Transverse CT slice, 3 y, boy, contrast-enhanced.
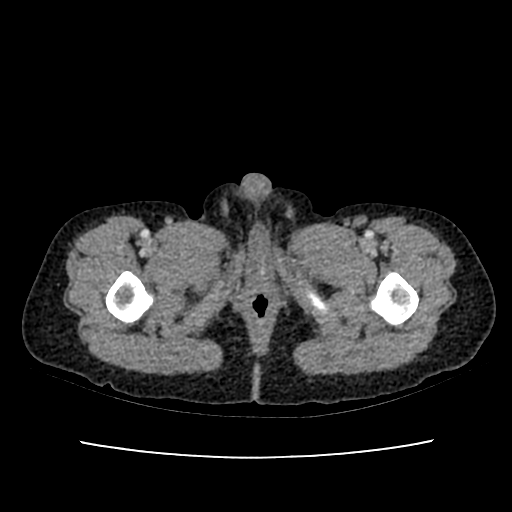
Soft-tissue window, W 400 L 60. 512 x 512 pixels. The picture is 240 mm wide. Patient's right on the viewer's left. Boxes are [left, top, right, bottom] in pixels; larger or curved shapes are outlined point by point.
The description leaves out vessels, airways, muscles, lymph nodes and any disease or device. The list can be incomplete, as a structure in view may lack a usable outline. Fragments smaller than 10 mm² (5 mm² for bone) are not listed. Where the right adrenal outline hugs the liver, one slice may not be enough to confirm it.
On this slice:
[{"structure": "right proximal femur", "location": ["[106, 271, 153, 322]"]},
{"structure": "rectum", "location": ["[243, 289, 276, 337]"]},
{"structure": "left proximal femur", "location": ["[372, 272, 418, 324]"]},
{"structure": "other bones", "location": ["[309, 294, 325, 309]"]},
{"structure": "skin surface", "location": ["outline 252,175 300,193 323,211 362,203 395,204 429,210 453,223 479,258 494,296 492,325 474,356 456,369 396,393 335,404 280,407 202,405 135,397 51,367 31,353 22,332 26,300 52,240 70,219 93,208 135,201 163,201 194,210 217,188"]}]